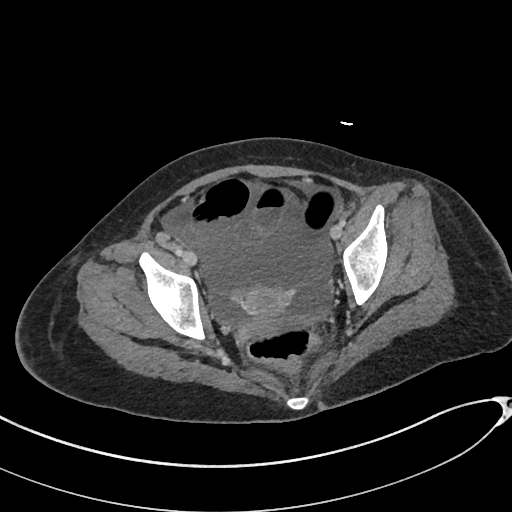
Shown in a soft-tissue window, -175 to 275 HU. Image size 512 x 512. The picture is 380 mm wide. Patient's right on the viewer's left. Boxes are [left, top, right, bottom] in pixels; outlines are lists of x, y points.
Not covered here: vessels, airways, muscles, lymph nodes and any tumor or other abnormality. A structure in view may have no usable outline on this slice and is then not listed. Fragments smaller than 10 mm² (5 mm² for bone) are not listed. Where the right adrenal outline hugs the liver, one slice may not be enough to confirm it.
Transverse CT slice, 15-year-old girl, with contrast.
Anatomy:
[{"structure": "small intestine", "location": ["outline 227,176 260,179 293,191 298,197 298,204 289,228 247,251 228,257 199,253 163,229 160,220 166,213 202,187"]},
{"structure": "large intestine", "location": ["outline 317,188 328,188 335,194 337,198 337,209 335,214 328,226 321,232 311,231 306,228 302,223 303,209 305,203 310,194"]},
{"structure": "rectum", "location": ["outline 293,327 313,328 321,335 323,340 323,344 310,357 300,375 279,375 252,363 248,359 245,350 245,343 248,340"]},
{"structure": "uterus and cervix", "location": ["outline 256,286 276,286 289,290 291,292 291,297 284,311 274,316 254,316 243,311 239,304 239,297 241,293 248,288"]},
{"structure": "bones", "location": ["outline 144,252 147,252 163,268 185,275 193,280 198,293 203,339 194,338 175,330 154,307 148,295 146,275 139,263 139,258", "[288, 398, 307, 408]", "outline 378,205 383,207 384,212 383,227 387,245 386,260 375,289 363,303 358,304 344,267 343,253 366,228"]},
{"structure": "skin surface", "location": ["outline 253,138 290,138 324,144 364,158 416,170 455,190 475,211 510,262 511,342 494,351 443,363 370,397 285,423 185,423 152,419 76,401 31,375 18,356 16,325 28,297 48,271 126,195 163,166 202,148"]}]